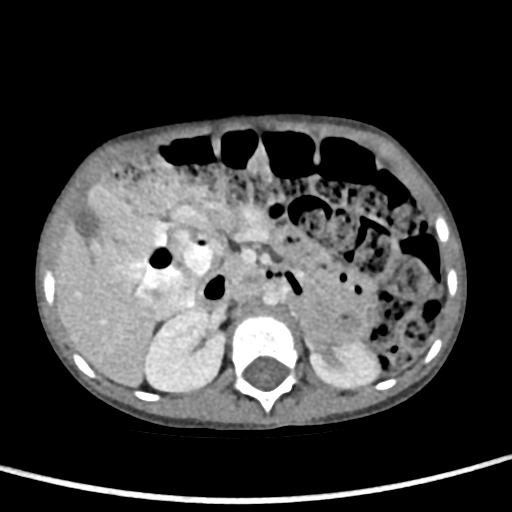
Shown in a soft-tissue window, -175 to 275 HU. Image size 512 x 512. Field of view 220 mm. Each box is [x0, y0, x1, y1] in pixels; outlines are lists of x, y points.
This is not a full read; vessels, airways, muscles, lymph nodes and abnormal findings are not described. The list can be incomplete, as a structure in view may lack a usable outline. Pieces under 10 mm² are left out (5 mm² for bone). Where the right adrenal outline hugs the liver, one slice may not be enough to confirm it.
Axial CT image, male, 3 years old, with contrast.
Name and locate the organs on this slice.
The vertebral canal is at [249, 358, 281, 387]. Liver: outline 68,223 86,241 97,275 151,312 155,324 144,357 143,380 137,386 120,384 100,372 77,350 64,329 57,307 56,263; area 16.4 cm². Gallbladder at [72, 206, 99, 239]; area 1.3 cm². Pancreas: [223, 253, 253, 278]. Duodenum: [197, 270, 230, 308]; outline 270,267 290,268 305,281 309,289 309,303 305,308 301,308 290,301 282,293 279,287 270,281 264,281 254,285 247,285 240,282 240,279 244,275 256,270; area 4.5 cm². The small bowel is at outline 198,199 215,199 236,210 263,208 270,222 288,223 319,249 366,279 373,290 374,305 362,334 332,345 324,352 312,350 290,309 309,308 310,283 266,243 237,243 228,239 231,250 223,263 214,268 211,268 214,261 212,240 205,233 190,236 181,250 175,253 169,238 169,217 184,202; area 20.2 cm². Large bowel at outline 242,125 327,131 356,138 382,156 417,196 435,229 441,249 443,320 426,349 401,373 381,377 379,362 363,340 376,304 374,287 369,279 315,243 289,221 269,219 263,206 237,208 215,197 200,197 184,200 172,209 167,216 166,228 173,254 178,256 191,238 204,235 211,245 211,264 197,285 195,305 161,322 155,320 144,303 113,286 98,273 89,243 99,237 101,220 86,198 101,173 130,154 158,142; area 82.5 cm². Right kidney: outline 192,310 209,316 207,329 194,348 196,350 202,348 217,332 222,332 225,337 219,369 208,383 197,389 157,389 148,382 145,373 145,362 152,341 167,321; area 8.9 cm². Left kidney at [310, 341, 378, 388]; area 4.3 cm². Bone at [44, 272, 54, 303]; [74, 355, 94, 377]; [138, 393, 155, 399]; outline 259,316 271,317 283,323 290,332 296,353 292,368 270,355 258,355 241,372 240,376 246,382 263,392 275,389 292,375 295,381 290,389 280,394 267,411 257,398 243,393 236,387 238,377 232,358 233,339 237,327 244,320; [379, 381, 393, 388]; [428, 342, 439, 358]; [436, 218, 448, 241]; [449, 272, 455, 288]. Body surface (skin) at outline 278,113 332,116 378,128 402,145 437,187 455,222 466,270 463,318 449,354 433,377 400,403 365,417 326,425 264,431 181,429 143,421 105,403 87,390 60,360 38,312 36,251 43,224 58,193 85,156 114,136 209,117.